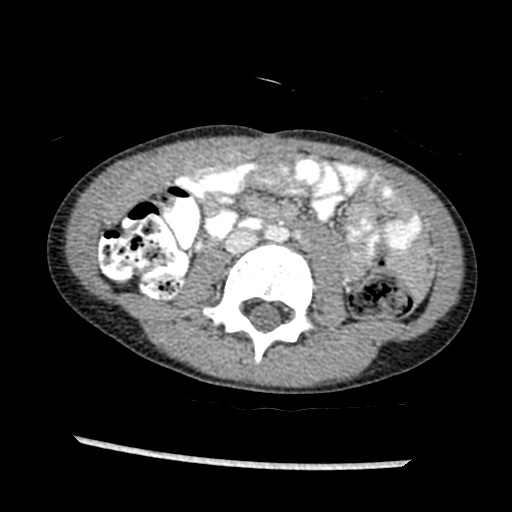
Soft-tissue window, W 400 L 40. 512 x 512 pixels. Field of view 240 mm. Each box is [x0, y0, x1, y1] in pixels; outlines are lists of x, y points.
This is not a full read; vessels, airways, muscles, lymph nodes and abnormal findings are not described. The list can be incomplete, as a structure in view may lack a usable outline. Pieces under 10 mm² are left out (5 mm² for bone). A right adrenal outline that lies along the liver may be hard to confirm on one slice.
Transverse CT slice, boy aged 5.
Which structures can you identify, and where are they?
Large bowel: outline 147,198 157,199 173,240 186,255 183,284 174,297 166,300 113,282 102,271 97,256 98,239 103,228 127,208; outline 381,258 394,258 427,265 431,271 429,286 414,309 402,318 358,319 351,313 348,305 348,288 374,261
Small bowel: outline 278,153 306,153 341,160 395,182 412,197 429,226 435,255 426,262 378,256 349,285 345,285 340,279 341,259 332,249 312,234 271,220 258,229 235,229 219,244 204,251 185,250 164,216 158,198 160,189 175,178 207,166
Bone: outline 267,246 283,246 305,261 313,286 304,313 310,327 302,330 295,341 273,340 257,362 251,336 243,330 226,331 225,324 222,321 216,323 204,313 204,309 215,308 221,303 230,270 236,263 250,252 with a hole 254,296 283,301 294,310 294,318 271,332 264,334 257,331 238,309 242,300
Body surface (skin): outline 218,124 268,131 319,130 339,134 387,152 431,180 460,215 471,239 476,261 473,303 452,340 423,363 380,381 330,393 284,395 221,387 193,379 136,354 77,314 58,291 47,259 48,233 65,196 91,169 123,150 175,131